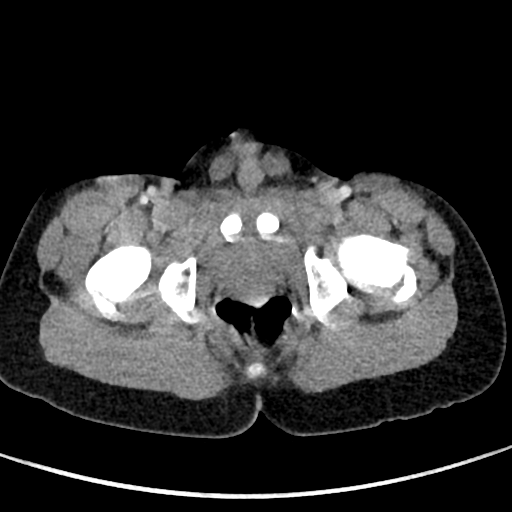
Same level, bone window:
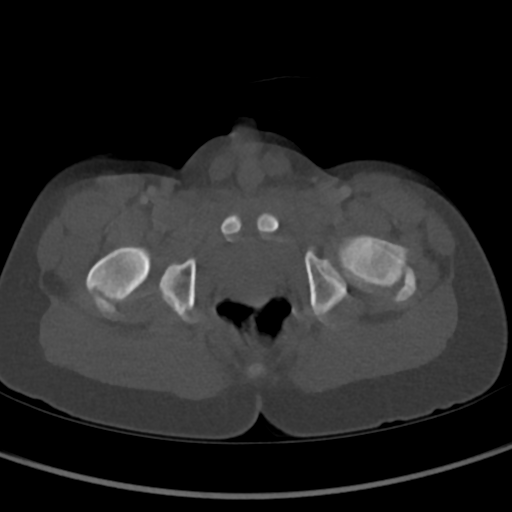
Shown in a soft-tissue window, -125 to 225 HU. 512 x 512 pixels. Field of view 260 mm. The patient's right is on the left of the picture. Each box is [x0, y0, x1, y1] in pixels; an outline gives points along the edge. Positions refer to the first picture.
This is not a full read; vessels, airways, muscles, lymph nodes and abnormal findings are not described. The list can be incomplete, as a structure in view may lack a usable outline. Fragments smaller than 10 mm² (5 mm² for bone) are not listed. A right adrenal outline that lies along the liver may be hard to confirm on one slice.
CT, axial slice, 4-year-old male, contrast given.
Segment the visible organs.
Upper right femur at outline 130,245 143,246 151,252 151,268 144,281 116,304 115,317 108,318 99,311 87,291 85,277 89,269 111,250 118,246; area 8.1 cm². Rectum at outline 285,286 297,293 301,303 301,315 291,337 272,355 255,357 247,354 224,333 212,317 212,300 218,293 271,293; area 12.0 cm². Bladder: outline 246,238 262,239 276,251 282,267 283,285 272,291 249,293 239,293 223,285 220,278 220,267 224,254 229,248; area 7.4 cm². Upper left femur: outline 355,234 377,236 407,248 406,262 414,270 417,279 415,291 409,298 397,302 394,300 397,293 395,285 380,286 361,282 353,279 342,269 337,256 338,243 343,236; area 9.1 cm². The remaining bones are at outline 189,258 192,258 195,261 195,298 193,307 188,313 188,315 194,319 186,321 181,318 162,298 159,289 159,282 168,266 173,263 182,263; [221, 214, 241, 240]; [257, 213, 278, 235]; outline 310,249 318,258 327,259 339,272 343,271 349,277 345,282 346,296 328,311 324,321 320,320 314,314 310,304 310,288 304,262 304,257; [355, 281, 370, 288]. Body surface (skin) at outline 240,124 249,124 267,132 278,144 326,172 355,162 394,164 430,186 457,210 489,263 510,324 510,344 499,372 482,393 422,417 343,435 297,437 263,419 234,437 200,441 99,425 1,386 1,263 10,253 40,193 67,168 92,160 113,160 141,168 181,168 205,144 227,136.